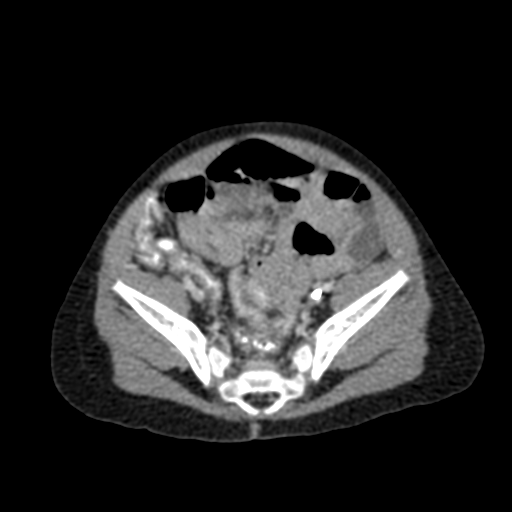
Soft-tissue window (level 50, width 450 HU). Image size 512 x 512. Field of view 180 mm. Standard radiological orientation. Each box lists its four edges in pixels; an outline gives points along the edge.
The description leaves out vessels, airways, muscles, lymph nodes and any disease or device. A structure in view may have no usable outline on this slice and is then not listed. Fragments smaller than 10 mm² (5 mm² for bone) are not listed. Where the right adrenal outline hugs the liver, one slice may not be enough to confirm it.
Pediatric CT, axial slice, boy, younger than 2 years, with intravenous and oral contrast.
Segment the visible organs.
Small bowel: outline (250, 136) (267, 138) (306, 158) (361, 178) (374, 195) (385, 235) (384, 248) (364, 267) (315, 279) (299, 300) (276, 311) (259, 309) (244, 299) (241, 279) (247, 266) (243, 259) (230, 267) (203, 261) (222, 282) (221, 298) (214, 302) (189, 275) (148, 269) (135, 255) (136, 222) (152, 188) (163, 180) (193, 172) (235, 141)
Large bowel: outline (237, 266) (241, 266) (242, 268) (242, 272) (239, 277) (241, 298) (247, 305) (261, 312) (267, 319) (275, 318) (281, 310) (288, 305) (295, 303) (298, 305) (293, 329) (289, 336) (284, 337) (276, 335) (250, 324) (243, 317) (236, 316) (229, 295) (228, 274)
Rectum: left=232, top=323, right=282, bottom=355
Bone: outline (118, 281) (158, 301) (190, 321) (206, 340) (206, 354) (213, 347) (229, 358) (222, 375) (219, 377) (211, 372) (209, 382) (205, 384) (180, 351) (113, 288); outline (399, 270) (406, 275) (407, 280) (374, 316) (346, 340) (320, 376) (313, 379) (310, 366) (300, 373) (303, 378) (300, 394) (287, 399) (270, 413) (265, 410) (280, 398) (278, 391) (247, 391) (241, 394) (241, 400) (257, 410) (255, 414) (223, 397) (219, 387) (224, 382) (236, 380) (251, 370) (271, 370) (285, 380) (293, 380) (300, 373) (294, 357) (305, 345) (314, 354) (315, 334) (319, 328) (333, 315)
Body surface (skin): outline (255, 121) (298, 122) (325, 130) (364, 154) (397, 187) (421, 221) (479, 320) (484, 339) (483, 363) (466, 389) (434, 403) (409, 407) (325, 433) (227, 443) (179, 439) (94, 419) (73, 407) (60, 394) (50, 367) (54, 320) (94, 238) (117, 201) (152, 162) (178, 142) (216, 126)